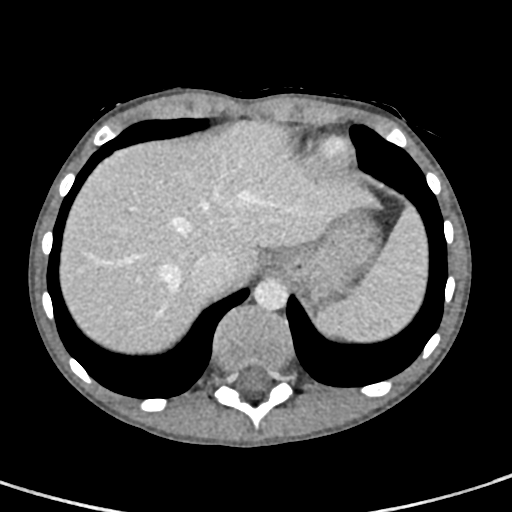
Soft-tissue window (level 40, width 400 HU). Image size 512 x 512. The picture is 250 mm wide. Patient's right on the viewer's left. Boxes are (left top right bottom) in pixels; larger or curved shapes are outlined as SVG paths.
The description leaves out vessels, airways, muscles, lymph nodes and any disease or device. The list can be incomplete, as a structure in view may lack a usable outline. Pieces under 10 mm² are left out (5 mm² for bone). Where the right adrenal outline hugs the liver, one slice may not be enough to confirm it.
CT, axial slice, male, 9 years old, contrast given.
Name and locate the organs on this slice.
| Structure | Location |
|---|---|
| Vertebral canal | (236 365 269 399) |
| Right lung | outline M181 118L203 120L206 125L182 135L118 147L100 159L77 190L61 232L57 282L65 309L75 327L92 344L110 354L131 358L163 356L188 335L207 308L241 290L247 291L240 303L219 318L211 337L207 364L184 391L168 397H133L113 391L97 381L70 354L58 332L48 290V263L54 243V227L66 195L95 152L139 122Z |
| Left lung | outline M353 126H365L400 148L421 171L435 197L443 222L447 276L439 324L406 367L390 377L364 385H329L315 379L296 354L286 314L290 298L299 303L315 331L327 341L348 346L379 344L397 336L414 321L424 304L430 278V243L418 208L404 193L360 167L356 146L350 136Z |
| Heart | (295 133 354 179) |
| Liver | outline M241 122L282 125L289 135L299 168L309 178L317 182L348 181L357 184L376 198L382 208L358 207L347 211L335 218L320 237L310 241L261 247L257 251L254 275L238 287L234 286L237 270L227 253L220 250L202 253L193 264L190 277L205 301L183 331L162 349L123 351L91 336L78 324L68 307L60 273L66 225L89 177L105 160L126 148L155 142L206 139Z |
| Spleen | outline M409 206L419 216L427 248L425 286L412 317L397 332L377 341L350 339L321 329L316 321L318 313L354 290L382 253L400 216Z |
| Stomach | outline M359 209L372 213L382 233V244L375 261L347 295L323 307L313 308L280 277L259 272L260 250L318 240L336 219Z |
| Bone | (42 232 51 253); (42 292 52 318); (59 174 73 195); (69 359 90 382); (94 126 114 145); (141 399 165 411); outline M281 383L287 384L291 389V393L283 401L277 403L269 409L260 418L257 423V426L248 414L233 406L223 404L215 395L218 389L222 386H225L234 390L237 393L240 402L246 403L252 408H257L270 398L271 391Z; (362 382 390 396); (387 129 405 146); (423 334 439 357); (426 173 440 193); (444 221 453 242); (445 277 454 301) |
| Body surface (skin) | outline M180 87L243 97L299 93L342 95L362 100L402 119L433 157L453 192L465 223L471 258L469 294L461 324L449 349L433 371L399 402L353 427L311 439L256 447L205 445L160 437L118 419L88 399L62 373L40 333L30 298V249L40 212L62 167L100 117L129 100Z |